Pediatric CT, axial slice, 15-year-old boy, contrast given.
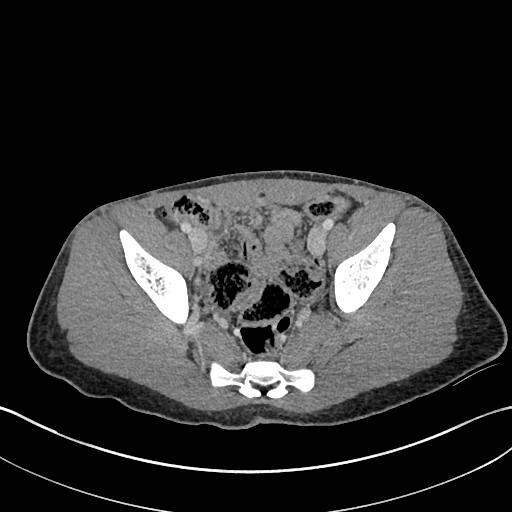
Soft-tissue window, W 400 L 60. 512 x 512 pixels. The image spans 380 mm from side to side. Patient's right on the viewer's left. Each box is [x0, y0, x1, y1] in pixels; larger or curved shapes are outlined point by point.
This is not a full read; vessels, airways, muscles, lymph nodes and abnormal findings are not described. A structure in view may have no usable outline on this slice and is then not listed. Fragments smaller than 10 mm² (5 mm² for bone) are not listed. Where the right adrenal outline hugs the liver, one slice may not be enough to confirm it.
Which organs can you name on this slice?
Small bowel, large bowel and rectum.
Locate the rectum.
At [237, 315, 292, 358].
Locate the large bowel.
At [159, 194, 212, 228]; outline 298,237 305,239 308,252 325,258 326,284 316,297 297,299 284,314 258,323 234,322 209,304 204,279 212,268 225,260 236,259 270,276 290,258 292,243; [302, 194, 351, 220].
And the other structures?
- Small bowel: outline 271,203 296,209 303,216 303,223 294,230 289,257 272,273 266,274 239,257 235,240 226,235 222,246 227,258 204,272 202,260 210,237 213,209 256,208
- Bone: outline 122,230 125,230 151,256 178,272 184,279 188,296 188,314 183,323 177,323 164,315 132,275 120,240; outline 258,361 275,362 289,372 302,369 309,370 313,374 313,386 307,391 302,391 288,383 285,386 287,391 285,394 278,398 272,398 267,393 280,384 278,379 265,384 250,379 248,381 250,386 260,394 249,398 240,391 240,386 235,383 222,386 214,386 212,384 210,373 214,363 231,374 239,375 246,364; outline 389,223 395,226 395,232 389,247 388,263 380,280 362,305 352,312 344,312 335,299 334,276 336,269 344,260 369,245
- Body surface (skin): outline 268,170 320,172 361,180 405,192 432,207 449,226 479,284 503,321 507,343 502,353 454,383 359,421 325,427 262,423 243,429 177,423 136,411 113,399 92,397 45,372 34,361 27,343 34,306 61,247 85,216 110,202 159,188 214,176